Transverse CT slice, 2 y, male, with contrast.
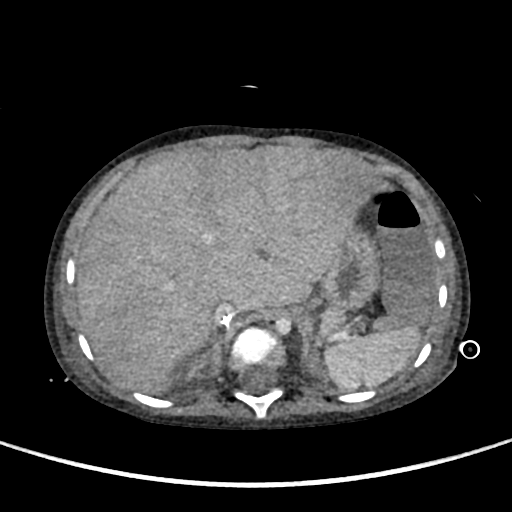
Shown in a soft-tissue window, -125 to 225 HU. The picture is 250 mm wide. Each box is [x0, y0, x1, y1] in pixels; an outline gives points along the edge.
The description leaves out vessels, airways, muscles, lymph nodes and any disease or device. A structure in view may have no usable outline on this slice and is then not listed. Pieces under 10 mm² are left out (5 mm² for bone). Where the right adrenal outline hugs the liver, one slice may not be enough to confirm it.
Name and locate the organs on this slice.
Vertebral canal: [240, 366, 275, 394]. Liver: outline 265,146 290,147 357,166 380,177 384,185 364,199 337,250 305,298 243,312 222,300 211,313 208,337 173,365 162,387 139,389 116,380 103,368 86,337 76,299 78,258 94,215 113,189 144,164 185,153. The spleen is at outline 407,327 417,328 419,340 407,362 389,378 370,387 346,390 330,376 324,363 324,353 328,348 370,334. Stomach at outline 355,229 362,230 373,245 377,257 379,280 374,294 367,302 357,309 345,310 326,300 321,284 346,236. Pancreas at [319, 308, 345, 336]. Large bowel: outline 388,189 401,189 411,196 421,213 431,246 435,293 430,318 424,329 416,325 386,330 373,327 377,317 387,314 382,304 383,257 372,197. Right adrenal: outline 219,342 221,344 221,358 218,373 212,377 212,363 210,361 193,374 189,375 189,369 213,345. The bone is at [67, 261, 74, 282]; [79, 336, 92, 359]; [134, 393, 170, 407]; [234, 329, 275, 361]; outline 275,390 279,390 281,394 268,405 262,416 258,416 253,407 236,396 236,394 239,392 245,395 261,397; [340, 391, 373, 402]; [415, 344, 430, 366]; [435, 241, 444, 257]; [439, 286, 446, 306]. Body surface (skin) at outline 200,124 266,129 319,128 353,134 390,150 427,181 455,223 469,275 469,320 455,366 436,387 400,409 362,421 293,429 204,429 163,425 125,415 89,397 64,374 50,346 44,322 46,264 64,211 85,183 125,150 161,132.